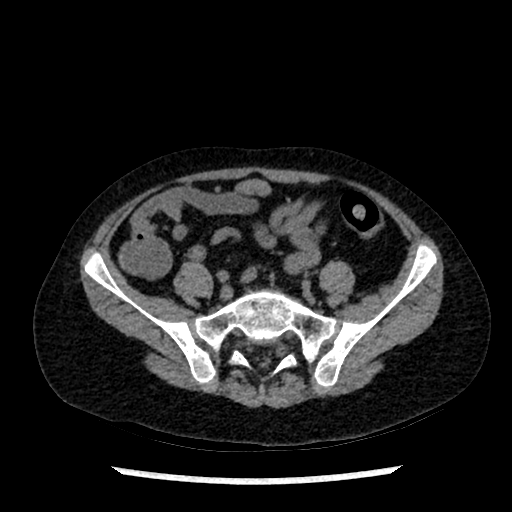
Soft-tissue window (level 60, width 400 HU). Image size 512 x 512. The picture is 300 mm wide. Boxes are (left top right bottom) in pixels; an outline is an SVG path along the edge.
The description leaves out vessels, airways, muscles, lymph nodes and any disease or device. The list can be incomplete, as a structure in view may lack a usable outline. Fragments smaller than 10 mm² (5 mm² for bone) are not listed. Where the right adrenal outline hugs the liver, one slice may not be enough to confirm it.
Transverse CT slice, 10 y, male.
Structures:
[{"structure": "large intestine", "location": ["(117 228 172 280)", "(338 190 384 238)"]},
{"structure": "small intestine", "location": ["outline M177 186H187L209 193L232 191L241 196L254 198L258 207L250 213L210 214L189 203H184L181 206V218L179 221L163 211H158L147 218L155 226L154 231L131 226V216L136 208L160 192Z", "(172 224 187 240)", "(186 243 206 261)", "(211 227 241 244)", "(240 266 257 282)", "outline M302 194L307 195V201L320 198L325 203L318 209L311 223L314 224L326 217L328 224L320 239L321 256L319 261L298 273L289 274L284 269V261L290 254L298 250L292 244L290 237L287 234L280 235L275 245L272 248H267L258 242L251 224L252 222H266L275 208Z"]},
{"structure": "urinary bladder", "location": ["(234 179 271 197)"]},
{"structure": "bones", "location": ["outline M95 253L101 257L116 286L137 306L156 319L171 323L185 322L187 324L194 343L208 355L215 371L211 379L206 382L197 380L191 371L185 354L175 340L161 326L131 303L95 280L85 270V265Z", "outline M261 292L282 295L318 315L335 321L333 333L320 343L311 360L303 352L302 339L292 329L270 338L256 339L234 326L224 335L217 348L196 331L195 322L198 318L209 316L244 296Z", "(232 351 248 365)", "(274 355 296 372)", "outline M420 246L429 248L436 258L428 272L351 347L340 366L335 382L326 386L318 383L314 375L318 363L333 348L334 341L343 323L363 324L378 315L403 288Z"]},
{"structure": "skin surface", "location": ["outline M202 146L326 148L375 166L421 198L453 232L475 268L487 296L489 342L483 362L471 382L445 404L367 437L278 447L175 437L136 425L106 421L65 402L52 389L41 370L33 336L36 299L64 239L81 213L117 179L165 154Z"]}]